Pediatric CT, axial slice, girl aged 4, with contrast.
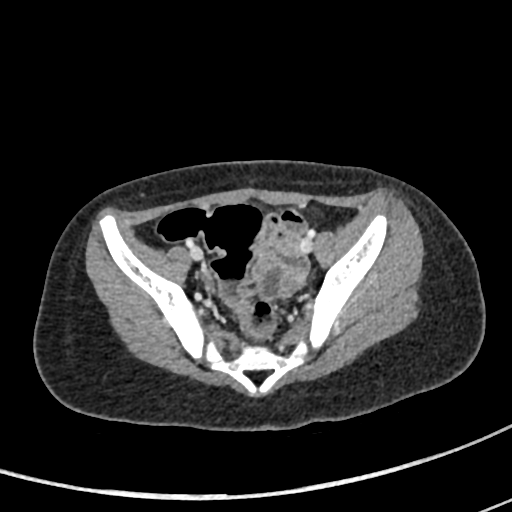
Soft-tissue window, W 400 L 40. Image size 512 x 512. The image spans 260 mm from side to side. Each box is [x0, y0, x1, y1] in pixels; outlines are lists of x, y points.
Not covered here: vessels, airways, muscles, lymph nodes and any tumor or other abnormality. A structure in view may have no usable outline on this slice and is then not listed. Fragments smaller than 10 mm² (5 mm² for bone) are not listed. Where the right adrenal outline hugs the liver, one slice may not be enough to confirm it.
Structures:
[{"structure": "small intestine", "location": ["outline 286,208 299,212 307,223 306,232 300,242 300,249 309,260 307,283 285,299 255,299 244,306 238,289 250,272 250,263 255,253 254,244 260,237 266,215 268,212 280,212"], "area": "12.1 cm²"},
{"structure": "large intestine", "location": ["outline 228,203 254,206 263,215 259,234 252,244 253,253 247,274 236,288 237,299 241,304 239,317 219,295 218,283 210,268 202,239 188,237 180,242 167,242 156,232 160,219 174,209 195,206 211,210"], "area": "14.6 cm²"},
{"structure": "rectum", "location": ["outline 255,301 265,301 269,303 275,314 275,328 273,334 268,339 261,342 256,341 248,336 242,327 243,310 248,304"], "area": "3.0 cm²"},
{"structure": "bones", "location": ["outline 107,215 115,220 119,234 131,252 148,269 177,284 183,291 203,337 199,357 194,357 183,346 156,301 115,262 100,225 100,221", "outline 301,342 306,348 305,352 300,356 302,362 289,369 263,392 260,391 260,387 266,379 274,373 275,370 273,368 242,370 242,374 255,387 255,391 252,392 230,374 214,369 212,367 213,363 207,358 208,346 212,343 225,363 237,360 247,348 264,349 277,357 287,359", "outline 378,215 383,216 386,220 381,248 335,317 326,337 320,345 315,347 310,339 310,332 315,300 325,276 328,270 359,240"]},
{"structure": "skin surface", "location": ["outline 270,159 375,170 418,189 445,213 471,250 485,304 483,339 469,366 441,387 378,411 343,421 283,431 220,432 135,425 84,415 61,403 38,372 34,358 34,328 50,258 75,214 102,192 143,176 204,163"]}]